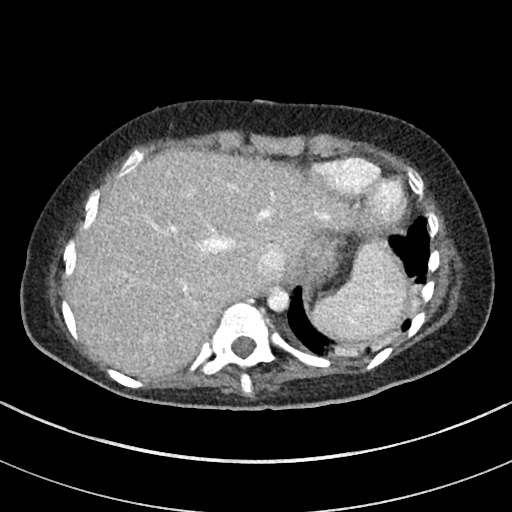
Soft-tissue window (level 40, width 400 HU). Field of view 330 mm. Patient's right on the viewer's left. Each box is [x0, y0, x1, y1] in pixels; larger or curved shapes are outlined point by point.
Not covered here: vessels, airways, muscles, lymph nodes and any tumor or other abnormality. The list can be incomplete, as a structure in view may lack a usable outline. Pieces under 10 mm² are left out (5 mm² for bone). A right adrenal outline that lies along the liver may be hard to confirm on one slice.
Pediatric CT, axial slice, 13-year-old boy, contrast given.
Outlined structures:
| Structure | Location |
|---|---|
| Liver | outline 186,150 262,159 294,168 347,208 361,225 325,228 312,233 299,248 291,275 232,296 219,311 196,352 183,366 160,375 131,373 100,359 80,336 69,295 78,248 104,197 115,183 152,158 |
| Spinal canal | [232, 337, 255, 355] |
| Left lung | outline 298,291 301,295 303,309 307,318 313,327 327,340 327,344 320,353 316,353 304,345 294,334 288,324 287,311 292,296; [390, 218, 429, 281] |
| Stomach | [299, 237, 336, 277] |
| Heart | outline 342,156 377,162 402,180 409,194 410,209 400,225 391,229 376,229 366,225 348,206 320,188 307,175 306,169 314,162 |
| Spleen | outline 369,243 380,246 403,275 406,291 401,312 388,329 370,337 356,339 330,334 315,323 314,307 320,299 335,294 350,279 359,248 |
| Bones | [63, 304, 75, 335]; [64, 244, 75, 273]; outline 96,194 98,198 95,215 92,221 86,226 86,215 88,211 86,206 91,197; outline 111,370 119,372 135,380 139,383 139,385 136,387 131,387 120,383 111,376; [127, 152, 141, 164]; outline 236,304 247,304 260,314 267,330 267,343 272,359 259,361 252,365 228,362 216,371 208,373 204,367 215,359 216,354 212,351 200,363 193,366 203,346 207,344 212,347 214,335 225,312; [242, 376, 249, 391]; outline 274,334 279,336 291,348 312,356 322,358 326,360 328,364 324,367 321,367 304,362 296,355 275,342 272,338; [369, 348, 390, 367]; [410, 314, 423, 334]; [411, 175, 421, 192]; [422, 282, 433, 299]; [428, 216, 437, 233]; [429, 252, 439, 269] |
| Skin surface | outline 204,98 357,106 402,118 436,140 469,185 489,235 495,285 491,310 477,340 441,369 366,399 309,409 253,412 169,407 126,399 80,377 38,349 24,328 20,286 28,241 46,201 74,164 125,121 159,106 |